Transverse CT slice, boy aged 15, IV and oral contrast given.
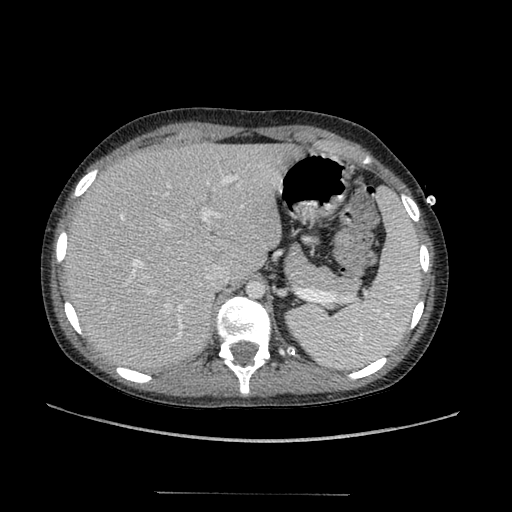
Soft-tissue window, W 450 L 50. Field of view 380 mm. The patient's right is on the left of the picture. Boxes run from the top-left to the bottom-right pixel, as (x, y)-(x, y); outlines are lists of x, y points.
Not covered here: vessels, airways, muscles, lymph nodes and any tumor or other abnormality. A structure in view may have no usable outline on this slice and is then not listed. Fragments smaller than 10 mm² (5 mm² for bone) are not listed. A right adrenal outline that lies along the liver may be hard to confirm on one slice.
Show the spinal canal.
Outline (241, 340) (250, 341) (255, 344) (258, 348) (256, 353) (247, 361) (238, 360) (229, 350) (229, 348) (235, 342).
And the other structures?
- Liver: outline (202, 143) (299, 144) (306, 147) (284, 168) (275, 185) (275, 201) (281, 220) (279, 240) (269, 250) (267, 260) (242, 285) (228, 285) (215, 294) (209, 336) (205, 347) (195, 358) (158, 372) (121, 367) (104, 358) (85, 340) (65, 290) (63, 263) (74, 211) (99, 173) (119, 158)
- Spleen: outline (379, 185) (395, 192) (407, 212) (419, 244) (421, 290) (403, 338) (394, 349) (363, 367) (335, 370) (314, 361) (289, 330) (284, 315) (310, 303) (317, 304) (330, 316) (359, 302) (368, 292) (378, 272) (386, 238) (386, 225) (376, 199)
- Stomach: outline (313, 153) (345, 160) (353, 168) (354, 176) (350, 189) (338, 210) (316, 223) (306, 224) (292, 219) (286, 213) (279, 190) (280, 180) (286, 171) (302, 158)
- Pancreas: outline (294, 241) (300, 245) (304, 254) (315, 266) (326, 266) (340, 278) (358, 278) (361, 280) (359, 288) (356, 291) (335, 289) (322, 290) (310, 286) (291, 284) (286, 278) (284, 259) (290, 245)
- Small intestine: outline (303, 233) (317, 233) (320, 237) (319, 245) (310, 246) (305, 244) (300, 239) (300, 235)
- Large intestine: outline (359, 176) (374, 186) (373, 199) (379, 215) (379, 223) (373, 229) (376, 240) (374, 245) (376, 262) (360, 276) (339, 272) (333, 257) (333, 236) (339, 226) (340, 214) (350, 199)
- Skeleton: outline (63, 232) (67, 237) (66, 251) (64, 257) (59, 261) (56, 255) (56, 245) (58, 238); outline (67, 302) (72, 306) (75, 312) (80, 327) (80, 333) (74, 328) (67, 318) (64, 308); outline (94, 170) (96, 170) (95, 177) (89, 186) (80, 195) (75, 195) (76, 187) (81, 179); outline (119, 367) (148, 375) (150, 379) (145, 382) (135, 382) (128, 380) (122, 377) (117, 372) (117, 368); outline (238, 296) (258, 303) (266, 311) (269, 319) (267, 341) (269, 357) (265, 358) (264, 362) (249, 377) (247, 393) (240, 390) (239, 378) (225, 363) (225, 359) (219, 355) (221, 345) (225, 341) (218, 329) (219, 310) (229, 299) with a hole (240, 339) (255, 342) (259, 346) (252, 366) (244, 368) (234, 365) (230, 361) (233, 357) (229, 345); outline (381, 357) (384, 357) (386, 361) (379, 369) (373, 373) (359, 378) (350, 377) (350, 374) (366, 367); (364, 157)-(369, 163); outline (402, 195) (411, 199) (416, 205) (419, 212) (419, 216) (416, 221) (410, 217) (403, 203); outline (419, 302) (423, 303) (423, 310) (417, 323) (413, 327) (411, 327) (411, 318) (413, 310); outline (423, 245) (426, 248) (429, 257) (427, 270) (425, 271) (422, 268) (419, 259) (419, 251) (421, 246)
- Outer skin contour: outline (178, 108) (304, 110) (348, 120) (375, 135) (430, 197) (447, 254) (445, 303) (426, 349) (397, 382) (371, 395) (325, 405) (193, 409) (153, 403) (117, 391) (97, 380) (62, 350) (48, 321) (40, 277) (42, 245) (52, 209) (74, 171) (105, 138) (137, 118)